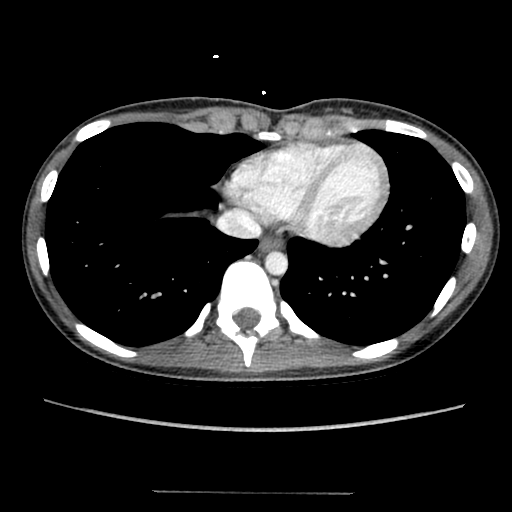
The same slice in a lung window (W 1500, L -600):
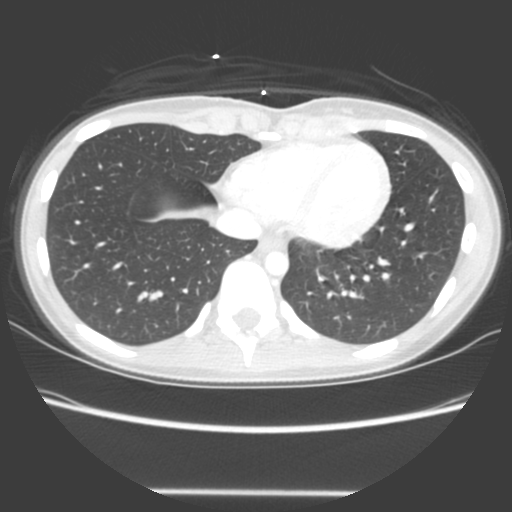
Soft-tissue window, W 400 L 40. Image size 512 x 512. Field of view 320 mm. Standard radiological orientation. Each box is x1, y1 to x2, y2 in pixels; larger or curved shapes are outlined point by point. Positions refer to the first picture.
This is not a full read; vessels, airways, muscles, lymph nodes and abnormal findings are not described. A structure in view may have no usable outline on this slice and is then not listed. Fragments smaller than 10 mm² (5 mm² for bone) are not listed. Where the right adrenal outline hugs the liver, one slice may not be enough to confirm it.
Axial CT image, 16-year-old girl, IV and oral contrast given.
On this slice:
Right lung at outline [139, 122, 168, 124, 194, 134, 242, 134, 260, 144, 256, 151, 232, 161, 214, 183, 207, 185, 215, 197, 214, 206, 168, 209, 150, 220, 200, 218, 226, 236, 257, 243, 252, 251, 227, 265, 216, 295, 201, 307, 186, 329, 160, 341, 127, 345, 93, 329, 64, 300, 50, 270, 46, 217, 58, 177, 76, 149, 85, 140, 111, 128] with a hole [158, 289, 162, 293, 159, 298, 137, 300, 143, 291, 151, 293]. The heart is at outline [321, 138, 360, 142, 371, 148, 385, 167, 388, 190, 383, 207, 371, 225, 350, 243, 329, 245, 265, 227, 225, 201, 223, 185, 226, 176, 243, 159, 281, 142]. Spinal canal at outline [243, 308, 252, 308, 257, 312, 259, 317, 255, 325, 243, 328, 236, 323, 234, 316, 239, 310]. The esophagus is at outline [269, 236, 278, 237, 281, 240, 281, 245, 278, 248, 268, 252, 262, 251, 260, 249, 260, 242, 263, 238]. Left lung at outline [364, 130, 402, 134, 426, 142, 451, 169, 463, 193, 465, 224, 453, 268, 429, 310, 408, 329, 388, 339, 373, 343, 347, 343, 323, 335, 305, 323, 282, 296, 280, 283, 290, 265, 288, 244, 292, 239, 334, 250, 347, 248, 357, 240, 360, 242, 384, 211, 392, 188, 390, 174, 384, 158, 358, 137, 358, 133] with a hole [407, 223, 414, 225, 408, 232, 403, 228] with a hole [379, 257, 390, 263, 381, 266, 377, 262] with a hole [342, 289, 354, 291, 361, 297, 343, 296]. Left breast: outline [326, 98, 352, 99, 390, 106, 413, 114, 421, 118, 424, 123, 414, 124, 386, 118, 356, 118, 335, 114, 309, 114, 304, 111, 303, 106, 306, 103]. Skeleton: outline [40, 238, 42, 238, 45, 243, 47, 253, 48, 268, 46, 273, 44, 273, 41, 268, 37, 254, 37, 242]; outline [52, 171, 55, 171, 57, 175, 55, 184, 50, 196, 45, 201, 43, 201, 41, 199, 42, 184, 46, 176]; outline [100, 120, 107, 120, 109, 122, 108, 126, 102, 131, 83, 140, 80, 141, 76, 138, 78, 132, 83, 127]; outline [78, 324, 89, 328, 107, 338, 117, 346, 134, 352, 135, 354, 130, 357, 125, 357, 99, 347, 80, 334, 76, 327]; outline [207, 304, 209, 304, 209, 311, 203, 320, 200, 330, 192, 335, 187, 335, 186, 332, 198, 319, 202, 310]; outline [244, 261, 251, 262, 263, 270, 271, 288, 275, 304, 274, 316, 278, 321, 276, 327, 261, 336, 254, 329, 261, 318, 257, 309, 245, 306, 231, 315, 232, 320, 239, 328, 236, 332, 237, 335, 254, 336, 257, 339, 248, 366, 245, 364, 239, 345, 226, 335, 216, 323, 219, 316, 218, 305, 224, 276, 232, 264]; x1=259 y1=132 x2=279 y2=139; outline [281, 302, 286, 303, 297, 318, 311, 329, 317, 335, 317, 337, 309, 338, 302, 334, 293, 332, 290, 329, 288, 321, 281, 312]; outline [389, 340, 395, 340, 397, 342, 396, 346, 392, 350, 381, 356, 374, 358, 361, 358, 353, 354, 373, 344]; outline [388, 120, 400, 122, 418, 128, 425, 134, 425, 136, 420, 137, 416, 135, 387, 130, 386, 121]; outline [452, 278, 455, 280, 455, 285, 451, 295, 440, 310, 433, 315, 432, 314, 435, 308, 436, 300, 445, 285]; outline [455, 162, 461, 165, 470, 175, 473, 183, 473, 188, 470, 192, 465, 191, 460, 185, 452, 166]; outline [470, 223, 472, 223, 475, 226, 476, 236, 471, 249, 468, 252, 466, 252, 462, 249, 462, 238, 466, 226]. Outer skin contour: outline [182, 96, 226, 98, 273, 108, 288, 108, 325, 98, 352, 98, 394, 106, 440, 127, 472, 155, 495, 198, 499, 244, 493, 269, 481, 293, 464, 315, 422, 353, 390, 369, 364, 375, 289, 382, 188, 381, 126, 371, 88, 356, 48, 318, 28, 281, 21, 241, 28, 192, 51, 152, 85, 121, 119, 106].